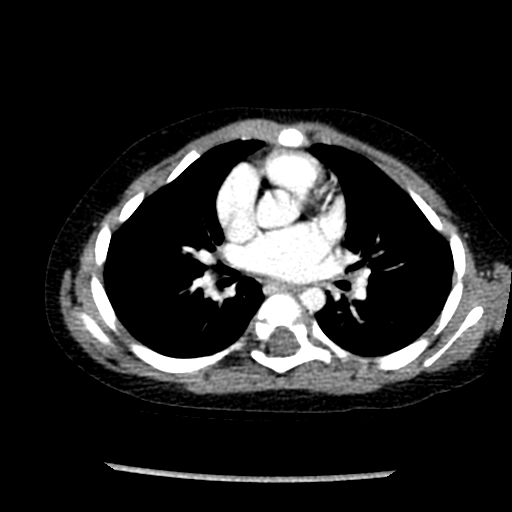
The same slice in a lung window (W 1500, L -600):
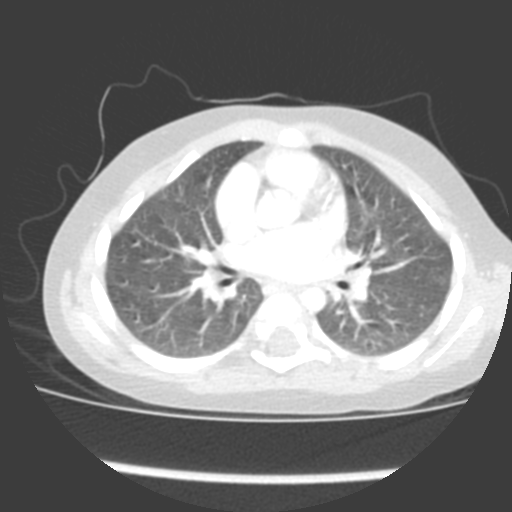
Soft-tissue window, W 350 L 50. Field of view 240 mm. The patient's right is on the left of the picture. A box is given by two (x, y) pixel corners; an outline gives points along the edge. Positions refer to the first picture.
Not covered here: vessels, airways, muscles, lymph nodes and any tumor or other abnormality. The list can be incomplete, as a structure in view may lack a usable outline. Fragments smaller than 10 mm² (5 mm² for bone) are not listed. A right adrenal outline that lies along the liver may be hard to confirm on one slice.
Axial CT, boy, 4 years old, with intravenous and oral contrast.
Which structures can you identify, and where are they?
- Vertebral canal: (269, 330)-(297, 356)
- Right lung: outline (238, 141) (252, 141) (258, 146) (229, 168) (215, 191) (213, 209) (221, 240) (214, 240) (202, 216) (201, 222) (210, 245) (203, 242) (195, 247) (180, 240) (179, 246) (172, 251) (187, 260) (195, 260) (205, 268) (198, 271) (188, 285) (163, 296) (180, 296) (186, 300) (198, 290) (201, 302) (204, 305) (213, 303) (218, 312) (225, 301) (238, 295) (238, 287) (243, 281) (251, 279) (258, 285) (262, 297) (242, 331) (225, 346) (199, 355) (169, 355) (139, 339) (118, 316) (106, 287) (110, 243) (150, 197) (171, 184) (212, 149)
- Left lung: outline (318, 145) (343, 148) (373, 164) (409, 197) (445, 240) (451, 252) (450, 286) (441, 309) (416, 338) (393, 351) (375, 355) (356, 353) (331, 339) (316, 317) (330, 301) (344, 302) (357, 317) (358, 303) (363, 302) (368, 293) (372, 272) (370, 263) (378, 255) (373, 251) (366, 254) (346, 245) (345, 195) (336, 173) (314, 153)
- Heart: outline (282, 150) (309, 153) (337, 176) (342, 189) (343, 267) (340, 273) (322, 281) (295, 283) (241, 270) (222, 254) (222, 227) (216, 209) (220, 187) (242, 161) (265, 152)
- Esophagus: (271, 280)-(301, 292)
- Bone: (82, 314)-(108, 342); outline (94, 277) (101, 285) (113, 311) (114, 328) (110, 327) (105, 322) (94, 301) (91, 290) (91, 283); (95, 226)-(110, 264); (119, 193)-(143, 220); outline (236, 343) (239, 344) (239, 347) (237, 349) (233, 349) (214, 362) (190, 372) (169, 372) (158, 369) (142, 359) (133, 349) (133, 346) (135, 345) (169, 358) (196, 359) (213, 356) (223, 352); outline (192, 151) (195, 151) (199, 155) (173, 179) (168, 181) (169, 176) (175, 168); outline (275, 294) (288, 295) (298, 306) (299, 315) (293, 320) (292, 324) (302, 324) (305, 327) (307, 340) (314, 347) (329, 353) (328, 362) (323, 359) (314, 358) (280, 372) (260, 363) (252, 356) (252, 352) (257, 351) (268, 358) (284, 358) (295, 355) (301, 347) (295, 334) (285, 325) (277, 325) (264, 339) (259, 337) (256, 332) (256, 324) (258, 322) (267, 322) (265, 318) (259, 319) (258, 313) (263, 304); (278, 129)-(302, 146); outline (314, 322) (323, 334) (334, 345) (345, 353) (344, 356) (339, 356) (330, 346) (314, 335); outline (421, 340) (426, 341) (425, 347) (415, 358) (405, 365) (396, 369) (384, 369) (380, 366) (380, 360) (382, 358); outline (411, 191) (419, 196) (438, 217) (442, 225) (440, 229) (438, 229) (431, 223) (412, 197); outline (477, 306) (480, 306) (483, 310) (478, 320) (467, 327) (429, 365) (425, 365) (424, 363) (426, 360) (437, 353) (447, 344) (460, 328) (467, 315); outline (453, 235) (455, 235) (459, 239) (464, 250) (465, 268) (463, 274) (459, 279) (462, 286) (462, 291) (458, 304) (451, 317) (446, 324) (436, 333) (435, 332) (439, 326) (442, 312) (448, 297) (459, 281) (450, 244)
- Body surface (skin): outline (238, 106) (335, 107) (370, 114) (421, 138) (451, 165) (489, 219) (511, 242) (510, 303) (489, 358) (474, 379) (419, 403) (394, 409) (309, 414) (207, 411) (157, 405) (126, 395) (86, 373) (64, 353) (48, 324) (44, 284) (54, 241) (77, 202) (106, 167) (142, 137) (195, 114)